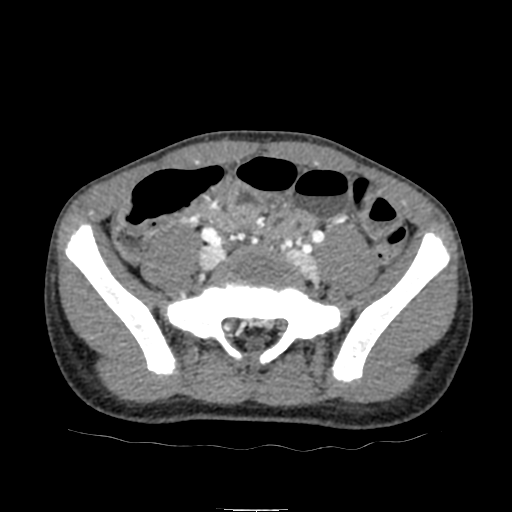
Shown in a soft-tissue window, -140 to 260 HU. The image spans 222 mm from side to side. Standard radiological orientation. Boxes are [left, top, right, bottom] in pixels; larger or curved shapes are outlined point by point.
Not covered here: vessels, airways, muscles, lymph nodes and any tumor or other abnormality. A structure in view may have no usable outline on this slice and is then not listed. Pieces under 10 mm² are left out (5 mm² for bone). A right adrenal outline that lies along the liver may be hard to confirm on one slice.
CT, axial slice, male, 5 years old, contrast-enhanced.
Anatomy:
Large intestine: outline 211,164 224,167 222,179 185,210 157,228 150,236 140,261 131,264 124,260 112,244 111,223 116,210 134,185 145,175 161,168 187,169; outline 360,177 368,178 377,185 381,192 397,207 406,225 405,244 397,256 386,265 376,256 372,237 361,224 354,209 352,180; about 16.0 cm² on this slice. The small intestine is at outline 259,155 289,160 298,172 312,169 343,172 349,181 350,209 304,235 287,237 273,244 265,242 258,234 226,232 211,225 202,225 196,214 186,214 202,198 209,202 211,210 221,210 224,203 217,198 216,187 239,164 with a hole 276,198 284,198 291,203 270,215 267,224 259,228 255,224 257,214; about 16.5 cm² on this slice. Skeleton at outline 83,224 90,226 99,254 110,273 149,310 173,356 174,368 171,373 158,374 148,369 144,353 132,333 66,255 71,236; outline 226,284 266,287 276,291 291,288 308,300 335,306 340,312 340,320 335,327 311,338 295,338 281,353 262,363 260,356 280,340 287,321 283,318 264,321 255,317 226,317 221,321 221,328 226,341 241,356 236,358 216,338 203,338 184,330 174,325 167,315 167,307 181,300 183,295 186,299 193,298 216,287 224,288; outline 427,233 432,233 441,240 449,256 448,262 378,336 366,356 361,376 350,381 337,379 332,368 351,328 369,305 385,295 403,277. The outer skin contour is at outline 230,130 290,131 326,138 412,181 447,211 459,235 468,269 472,323 463,358 451,383 424,413 404,423 373,430 225,420 144,424 102,413 85,403 70,388 54,358 44,313 48,247 62,208 80,188 110,171 187,138.